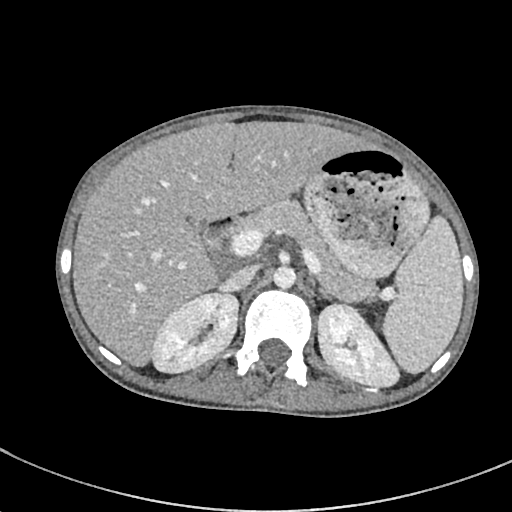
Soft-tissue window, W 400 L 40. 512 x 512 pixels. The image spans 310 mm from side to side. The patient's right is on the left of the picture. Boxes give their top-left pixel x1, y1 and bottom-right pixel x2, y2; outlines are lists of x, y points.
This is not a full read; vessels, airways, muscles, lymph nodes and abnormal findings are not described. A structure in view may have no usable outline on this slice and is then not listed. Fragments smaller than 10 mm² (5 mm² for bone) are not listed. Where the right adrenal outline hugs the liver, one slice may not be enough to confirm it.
Axial CT, female aged 15, contrast given.
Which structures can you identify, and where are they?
- Liver: outline [256, 122, 326, 126, 354, 134, 377, 146, 349, 149, 322, 157, 309, 166, 304, 182, 290, 195, 206, 223, 200, 231, 200, 238, 217, 275, 217, 285, 189, 297, 169, 311, 154, 330, 148, 362, 142, 366, 130, 364, 97, 338, 76, 299, 73, 258, 80, 218, 86, 205, 114, 167, 148, 142, 207, 124]; 121.1 cm²
- Right kidney: outline [211, 293, 226, 294, 237, 300, 237, 325, 230, 342, 220, 352, 191, 369, 175, 373, 157, 369, 152, 360, 152, 349, 156, 333, 164, 319, 182, 304]; 18.3 cm²
- Duodenum: outline [228, 217, 232, 217, 235, 219, 236, 228, 233, 232, 226, 235, 222, 239, 222, 248, 219, 251, 215, 253, 210, 253, 207, 250, 203, 240, 203, 231, 208, 225]; 2.8 cm²
- Pancreas: outline [284, 199, 293, 200, 303, 208, 326, 247, 347, 274, 374, 283, 368, 296, 357, 302, 346, 302, 329, 294, 320, 284, 318, 276, 321, 264, 315, 253, 311, 249, 301, 247, 291, 235, 280, 228, 268, 235, 256, 229, 237, 231, 239, 217]; 14.7 cm²
- Spinal canal: outline [272, 345, 277, 345, 281, 347, 284, 352, 284, 355, 280, 362, 275, 365, 267, 364, 262, 356, 263, 351]
- Stomach: outline [362, 149, 382, 150, 399, 158, 429, 205, 429, 221, 424, 231, 393, 271, 381, 278, 361, 277, 342, 267, 312, 222, 303, 199, 306, 180, 314, 164, 337, 154]; 43.9 cm²
- Left adrenal gland: x1=317 y1=287 x2=331 y2=300
- Left kidney: outline [336, 304, 351, 307, 372, 330, 398, 370, 399, 377, 395, 384, 375, 387, 357, 383, 337, 373, 326, 362, 318, 342, 318, 321, 326, 307]; 16.4 cm²
- Spleen: outline [436, 216, 447, 222, 458, 247, 463, 282, 462, 310, 457, 327, 439, 356, 422, 371, 411, 373, 397, 362, 382, 333, 382, 324, 390, 303, 398, 295, 394, 284, 396, 270]; 31.5 cm²
- Bones: x1=61 y1=250 x2=70 y2=272; x1=99 y1=347 x2=120 y2=364; outline [271, 290, 297, 296, 307, 307, 311, 325, 309, 336, 302, 349, 302, 361, 306, 367, 305, 385, 286, 376, 288, 369, 286, 362, 292, 351, 278, 337, 262, 340, 257, 346, 258, 359, 243, 374, 238, 372, 236, 354, 244, 342, 248, 310, 260, 294]; x1=366 y1=388 x2=375 y2=391; x1=432 y1=352 x2=449 y2=372; x1=463 y1=256 x2=473 y2=279
- Skin surface: outline [249, 104, 311, 108, 373, 126, 420, 158, 453, 197, 477, 257, 477, 306, 461, 355, 446, 376, 424, 395, 391, 409, 345, 417, 195, 407, 153, 399, 126, 389, 104, 374, 78, 343, 60, 299, 55, 260, 62, 222, 82, 176, 105, 154, 158, 124, 203, 110]